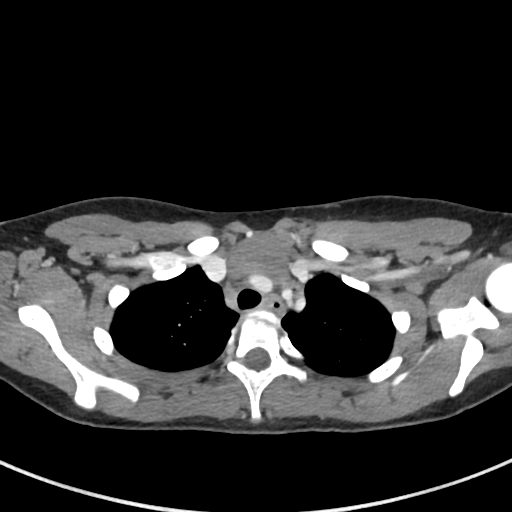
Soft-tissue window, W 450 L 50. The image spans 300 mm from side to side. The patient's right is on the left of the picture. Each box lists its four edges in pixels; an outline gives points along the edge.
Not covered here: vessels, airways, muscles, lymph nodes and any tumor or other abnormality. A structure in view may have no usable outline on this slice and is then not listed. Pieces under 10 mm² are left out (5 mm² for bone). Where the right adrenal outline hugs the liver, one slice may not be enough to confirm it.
CT, axial slice, 12-year-old female, with contrast.
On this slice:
[{"structure": "spinal canal", "location": ["left=245, top=349, right=269, bottom=369"]},
{"structure": "right lung", "location": ["outline (194, 266) (198, 266) (210, 281) (220, 287) (225, 305) (237, 314) (219, 355) (203, 365) (174, 371) (151, 368) (123, 355) (114, 345) (110, 333) (117, 308) (136, 289) (170, 280)"]},
{"structure": "left lung", "location": ["outline (321, 274) (331, 274) (350, 288) (373, 298) (389, 314) (394, 329) (391, 348) (387, 357) (366, 373) (332, 375) (314, 369) (282, 326) (282, 320) (288, 313) (299, 313) (304, 309) (306, 285)"]},
{"structure": "thymus", "location": ["left=227, top=236, right=292, bottom=283"]},
{"structure": "esophagus", "location": ["left=263, top=294, right=285, bottom=314"]},
{"structure": "skeleton", "location": ["outline (27, 305) (38, 305) (47, 312) (55, 326) (63, 348) (73, 358) (100, 375) (120, 380) (135, 387) (138, 391) (137, 399) (133, 401) (112, 389) (99, 385) (94, 391) (95, 404) (92, 407) (85, 407) (77, 403) (75, 400) (77, 384) (71, 372) (54, 353) (47, 340) (37, 330) (25, 325) (20, 320) (18, 310)", "left=93, top=327, right=112, bottom=354", "left=108, top=285, right=128, bottom=307", "left=153, top=265, right=185, bottom=279", "left=188, top=236, right=218, bottom=256", "outline (257, 310) (270, 312) (279, 320) (279, 327) (276, 331) (277, 339) (279, 341) (286, 336) (300, 356) (296, 357) (287, 353) (281, 346) (278, 353) (287, 364) (304, 372) (305, 378) (299, 379) (283, 373) (275, 376) (261, 391) (258, 404) (260, 414) (259, 417) (254, 418) (246, 387) (227, 368) (227, 365) (230, 361) (235, 361) (256, 372) (270, 366) (270, 355) (260, 346) (253, 347) (241, 357) (236, 355) (242, 324) (248, 314)", "left=312, top=240, right=347, bottom=261", "left=342, top=274, right=369, bottom=291", "outline (396, 356) (399, 356) (401, 358) (401, 361) (393, 373) (378, 382) (373, 382) (370, 380) (370, 374) (374, 370)", "left=392, top=311, right=410, bottom=333", "left=393, top=373, right=406, bottom=384", "outline (472, 297) (475, 297) (496, 318) (498, 326) (494, 329) (479, 327) (471, 333) (480, 342) (483, 353) (467, 375) (461, 390) (451, 395) (449, 390) (457, 377) (461, 354) (467, 337) (464, 334) (458, 334) (451, 338) (445, 338) (438, 320) (438, 313) (445, 308) (463, 307)", "left=486, top=263, right=511, bottom=312"]},
{"structure": "outer skin contour", "location": ["outline (369, 195) (433, 198) (485, 210) (510, 212) (510, 389) (461, 413) (428, 423) (354, 433) (309, 431) (245, 435) (83, 425) (53, 413) (1, 382) (1, 220) (108, 196) (141, 197) (228, 212) (319, 204)"]}]